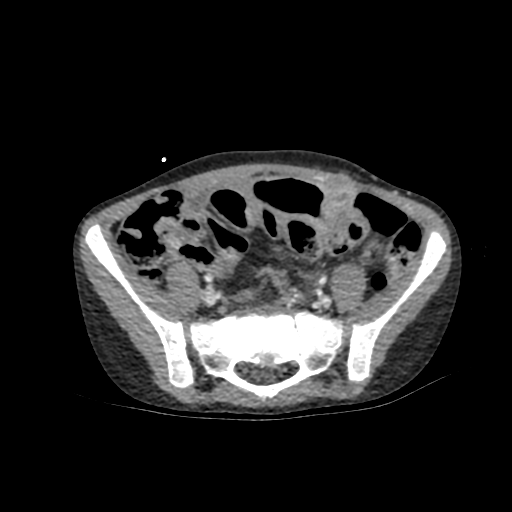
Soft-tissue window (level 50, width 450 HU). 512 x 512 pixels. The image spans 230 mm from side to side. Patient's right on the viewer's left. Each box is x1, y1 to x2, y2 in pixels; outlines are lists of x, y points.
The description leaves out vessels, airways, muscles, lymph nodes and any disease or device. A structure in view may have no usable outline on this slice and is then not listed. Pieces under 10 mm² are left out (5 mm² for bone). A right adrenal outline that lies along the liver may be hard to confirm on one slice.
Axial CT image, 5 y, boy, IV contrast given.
Anatomy:
- Large intestine: outline [170, 187, 181, 191, 184, 208, 200, 222, 204, 236, 179, 237, 173, 250, 163, 260, 162, 278, 151, 282, 134, 271, 120, 251, 116, 235, 121, 221, 136, 205]; outline [219, 188, 235, 189, 250, 201, 267, 207, 281, 219, 298, 218, 323, 232, 339, 229, 345, 233, 351, 247, 337, 256, 324, 253, 313, 260, 305, 260, 281, 237, 273, 239, 257, 226, 247, 234, 247, 251, 236, 263, 233, 273, 226, 277, 204, 220, 209, 209, 208, 197]; outline [362, 190, 373, 192, 405, 210, 418, 224, 422, 236, 419, 251, 407, 269, 394, 277, 381, 291, 373, 291, 369, 286, 369, 281, 373, 272, 387, 267, 385, 248, 389, 240, 351, 216, 352, 199, 357, 192]
- Small intestine: outline [180, 239, 194, 240, 211, 250, 216, 255, 221, 264, 222, 277, 219, 277, 210, 271, 199, 269, 193, 266, 184, 258, 178, 256, 175, 252, 175, 249]; outline [261, 176, 293, 176, 311, 180, 321, 185, 327, 195, 326, 213, 329, 219, 328, 224, 325, 226, 320, 225, 297, 215, 282, 217, 269, 206, 255, 201, 250, 195, 249, 185, 251, 180]; x1=347 y1=222 x2=367 y2=244; x1=363 y1=239 x2=383 y2=261
- Bones: outline [96, 224, 99, 226, 118, 267, 140, 300, 165, 320, 178, 322, 182, 325, 185, 353, 192, 370, 193, 381, 189, 385, 179, 387, 170, 381, 166, 353, 163, 350, 163, 344, 157, 331, 140, 306, 90, 249, 85, 237, 88, 230]; outline [301, 312, 339, 324, 341, 343, 325, 369, 271, 397, 261, 397, 209, 373, 200, 362, 200, 354, 192, 342, 191, 326, 210, 324, 229, 316, 284, 314, 293, 317] with a hole [241, 360, 262, 365, 295, 360, 300, 368, 282, 382, 257, 386, 234, 373, 233, 366]; outline [434, 231, 444, 241, 445, 250, 431, 272, 398, 306, 380, 329, 373, 343, 368, 375, 359, 381, 351, 380, 348, 375, 347, 362, 353, 325, 373, 322, 398, 301, 418, 272, 430, 234]
- Skin surface: outline [254, 150, 303, 150, 342, 158, 393, 186, 429, 200, 451, 222, 461, 256, 455, 304, 433, 355, 419, 374, 400, 389, 362, 403, 282, 414, 200, 413, 139, 401, 119, 388, 105, 371, 88, 336, 76, 285, 74, 239, 82, 220, 102, 202, 181, 164, 221, 152]